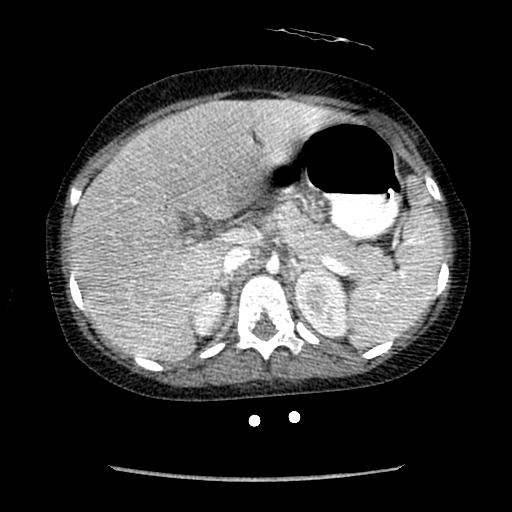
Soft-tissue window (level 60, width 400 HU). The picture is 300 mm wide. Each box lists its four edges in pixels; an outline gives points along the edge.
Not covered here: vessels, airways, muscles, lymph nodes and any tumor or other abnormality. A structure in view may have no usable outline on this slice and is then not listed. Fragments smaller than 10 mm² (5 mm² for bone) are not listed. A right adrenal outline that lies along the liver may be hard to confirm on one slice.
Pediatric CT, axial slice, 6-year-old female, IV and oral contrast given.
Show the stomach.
Outline (337, 122) (370, 126) (393, 148) (401, 183) (400, 209) (391, 228) (378, 238) (355, 239) (338, 229) (330, 219) (327, 199) (304, 179) (282, 189) (271, 184) (273, 172) (291, 159) (312, 132).
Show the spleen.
Outline (410, 175) (424, 184) (440, 222) (443, 258) (439, 274) (427, 306) (413, 323) (385, 341) (356, 346) (347, 332) (348, 294) (359, 281) (383, 274) (396, 264) (395, 252) (402, 241) (402, 229) (410, 210) (406, 185).
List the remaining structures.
Spinal canal: outline (259, 320) (269, 320) (272, 323) (274, 327) (274, 333) (272, 336) (267, 339) (263, 339) (255, 334) (255, 326)
Liver: outline (252, 100) (293, 102) (338, 112) (350, 118) (315, 127) (274, 166) (267, 184) (275, 195) (264, 210) (256, 237) (226, 250) (215, 281) (189, 308) (187, 324) (195, 347) (188, 356) (163, 363) (118, 347) (94, 321) (74, 267) (72, 227) (86, 189) (118, 152) (165, 118) (211, 102)
Pancreas: outline (288, 203) (316, 224) (334, 230) (356, 244) (371, 244) (378, 247) (388, 256) (390, 265) (379, 272) (354, 278) (348, 269) (333, 257) (326, 255) (318, 260) (312, 260) (298, 255) (268, 220) (273, 210)
Right adrenal gland: left=215, top=278, right=229, bottom=290
Left adrenal gland: left=294, top=263, right=309, bottom=273
Right kidney: outline (212, 291) (222, 292) (225, 296) (225, 304) (221, 315) (212, 331) (205, 336) (201, 336) (196, 332) (192, 325) (191, 314) (196, 303) (204, 295)
Left kidney: outline (310, 268) (327, 270) (335, 276) (341, 287) (345, 306) (345, 327) (343, 335) (340, 337) (329, 337) (319, 333) (307, 321) (298, 306) (295, 297) (296, 282) (300, 275)
Skeleton: left=69, top=272, right=84, bottom=309; left=70, top=188, right=80, bottom=203; left=136, top=356, right=161, bottom=370; left=201, top=343, right=223, bottom=357; outline (259, 276) (269, 277) (279, 284) (291, 320) (295, 325) (300, 322) (311, 332) (317, 338) (316, 343) (304, 340) (296, 353) (286, 345) (278, 345) (267, 357) (264, 357) (254, 347) (243, 348) (238, 345) (240, 342) (238, 308) (242, 291) (250, 280) with a hole (257, 317) (275, 318) (281, 324) (280, 331) (267, 341) (256, 337) (247, 329) (247, 324); left=364, top=341, right=391, bottom=358; left=426, top=178, right=439, bottom=199; left=435, top=264, right=448, bottom=293
Outer skin contour: outline (232, 64) (313, 68) (365, 82) (389, 95) (412, 117) (440, 158) (469, 223) (469, 275) (461, 308) (448, 337) (428, 360) (413, 371) (385, 383) (343, 391) (225, 401) (174, 401) (140, 395) (107, 381) (87, 367) (68, 345) (56, 316) (46, 270) (46, 219) (66, 171) (95, 126) (128, 94) (172, 74)